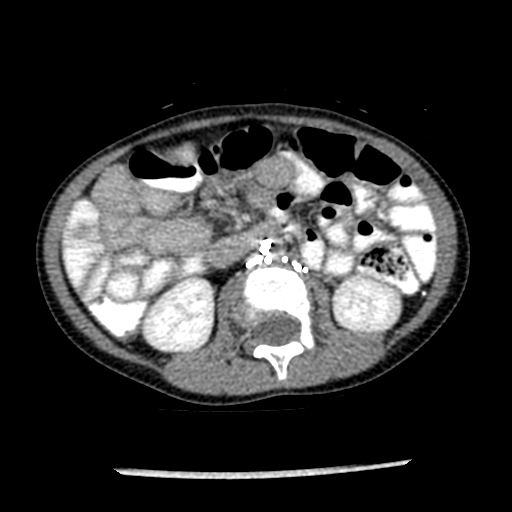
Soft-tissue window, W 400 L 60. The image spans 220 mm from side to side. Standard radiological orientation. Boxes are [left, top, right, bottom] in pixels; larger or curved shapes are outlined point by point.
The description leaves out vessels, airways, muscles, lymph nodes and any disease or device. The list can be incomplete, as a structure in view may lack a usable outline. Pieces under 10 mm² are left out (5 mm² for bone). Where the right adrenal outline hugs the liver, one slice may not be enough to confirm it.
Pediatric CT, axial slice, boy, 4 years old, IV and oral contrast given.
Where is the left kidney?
Outline 352,276 364,276 392,286 397,290 400,309 391,326 382,331 366,333 349,329 338,322 333,308 334,294 338,287; area 5.8 cm².
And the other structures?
Duodenum: outline 264,220 275,220 278,223 279,226 273,235 259,239 251,247 222,265 213,266 210,264 208,260 208,252 215,244 231,234 250,230; area 2.6 cm²
Small bowel: outline 112,162 123,164 129,177 139,185 179,195 193,194 191,215 212,227 211,243 204,254 206,273 171,281 145,297 116,298 101,289 97,296 90,297 84,304 82,302 62,260 62,229 72,202 80,197 91,199 98,175; outline 285,148 306,162 325,182 347,177 379,192 386,192 404,172 409,172 427,200 435,227 434,266 427,282 422,279 405,242 397,237 385,237 363,246 351,257 353,266 342,277 310,269 302,259 298,239 290,233 281,233 281,223 276,218 268,216 264,209 248,205 242,196 242,185 252,177 252,172; area 52.7 cm²
Large bowel: [87, 295, 150, 341]; outline 241,118 305,125 356,136 387,154 404,170 394,183 384,188 347,174 328,179 307,158 282,144 248,170 222,172 189,191 181,192 137,181 131,175 128,163 119,160 129,149 149,140; outline 395,239 402,244 419,282 420,286 415,293 404,293 391,281 374,275 360,273 355,270 354,259 358,254 370,246; area 29.5 cm²
Right kidney: outline 196,278 207,281 212,290 213,317 206,338 198,346 184,350 170,351 154,346 146,339 143,331 151,310 169,290; area 7.2 cm²
Bone: outline 270,268 283,268 299,277 305,286 309,303 307,315 313,345 310,348 302,345 303,350 287,363 286,376 283,379 279,379 276,369 265,357 256,357 253,352 261,344 282,346 292,341 300,343 302,323 285,310 257,310 246,300 244,294 249,275 255,270
Body surface (skin): outline 257,102 296,103 340,112 396,137 415,150 442,177 460,206 469,241 467,280 457,304 438,330 401,363 367,383 331,393 280,397 243,405 187,403 102,365 63,332 46,303 38,278 38,227 48,201 61,182 79,164 105,146 179,112 217,104